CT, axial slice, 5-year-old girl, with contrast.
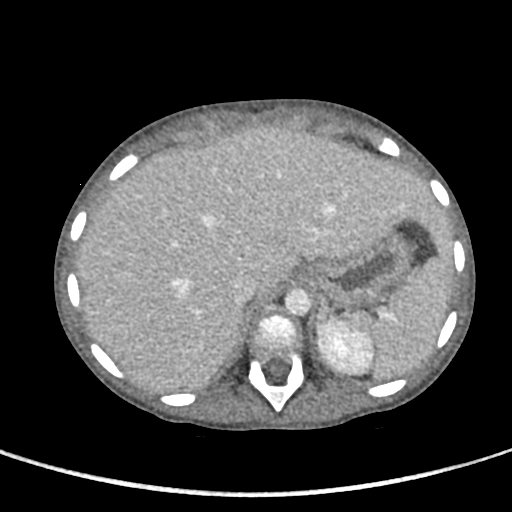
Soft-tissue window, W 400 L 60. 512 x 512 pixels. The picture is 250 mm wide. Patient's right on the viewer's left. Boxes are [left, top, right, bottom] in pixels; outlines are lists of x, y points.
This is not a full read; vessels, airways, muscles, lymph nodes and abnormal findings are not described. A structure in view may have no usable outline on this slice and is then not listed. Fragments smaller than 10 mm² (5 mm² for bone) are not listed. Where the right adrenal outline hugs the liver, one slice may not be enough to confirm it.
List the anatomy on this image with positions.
Liver: outline 255,128 280,128 317,136 412,174 428,188 445,214 453,258 450,262 442,259 429,231 409,216 355,253 303,256 291,266 281,282 269,289 261,289 251,275 242,275 235,280 231,291 232,297 241,303 235,338 215,377 207,385 187,391 162,392 142,387 124,375 87,329 77,274 78,253 86,230 108,194 148,159 174,148. Spinal canal: [265, 358, 288, 382]. Stomach at outline 391,229 397,230 408,239 410,264 406,276 385,297 367,306 349,307 333,299 321,288 315,276 315,267 319,261 358,254. Left adrenal gland: [316, 297, 329, 321]. The left kidney is at outline 334,321 343,321 355,325 366,331 370,336 373,343 374,357 371,370 366,375 335,373 324,363 317,346 317,325. The spleen is at outline 432,257 452,265 449,299 435,345 428,357 414,369 390,379 377,379 373,372 374,340 366,329 352,323 349,318 354,312 364,310 378,320 396,322 398,319 389,303 390,295 412,281 423,264. The bones are at [68, 275, 79, 304]; [70, 213, 85, 239]; [92, 345, 120, 376]; [111, 155, 136, 179]; [163, 394, 193, 405]; outline 293,356 296,356 300,361 303,377 300,384 283,403 282,406 279,409 276,409 251,382 249,377 250,369 252,364 256,362 259,365 265,381 270,386 283,386 287,382 288,376 292,369; [261, 316, 293, 340]; [370, 380, 403, 396]; [380, 139, 398, 155]; [431, 181, 448, 204]; [438, 314, 455, 345]; [454, 243, 463, 269]. The skin surface is at outline 271,98 322,100 365,112 398,132 436,168 457,201 471,241 475,294 469,326 459,348 440,375 417,396 387,411 333,427 303,430 222,431 167,421 136,407 110,390 84,363 68,339 54,295 54,261 60,233 74,201 93,172 120,143 142,127 195,106.